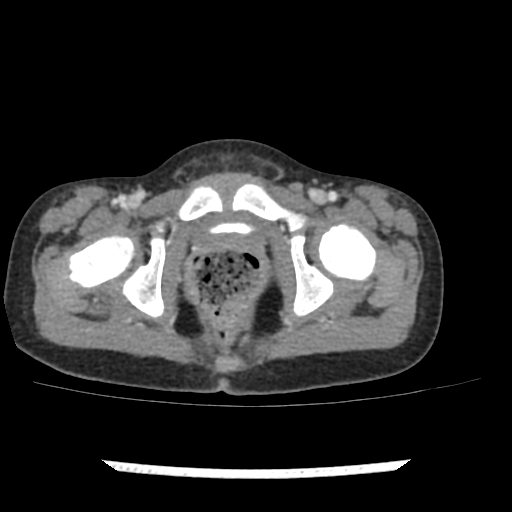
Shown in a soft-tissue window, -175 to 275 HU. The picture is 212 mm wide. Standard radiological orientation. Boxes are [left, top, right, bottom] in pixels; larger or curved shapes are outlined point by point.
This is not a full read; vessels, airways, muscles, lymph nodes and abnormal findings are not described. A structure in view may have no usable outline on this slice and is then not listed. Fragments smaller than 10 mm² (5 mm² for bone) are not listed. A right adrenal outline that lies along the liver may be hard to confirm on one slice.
CT, axial slice, girl aged 3, contrast-enhanced.
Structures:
Urinary bladder: outline 232,213 245,214 252,217 260,225 264,236 258,241 223,239 198,240 195,238 194,232 204,220 213,216
Rectum: outline 214,246 241,246 255,250 266,257 271,270 249,326 230,345 223,345 207,335 185,297 182,284 182,268 187,257
Right proximal femur: outline 110,235 125,235 132,241 135,251 128,266 120,273 92,287 85,287 71,280 69,278 71,273 69,266 70,256 100,238
Left proximal femur: outline 340,224 356,228 364,235 373,248 375,252 375,265 369,277 365,279 343,277 332,272 323,263 319,252 320,240 328,229
Other bones: outline 154,238 163,240 165,251 160,283 163,311 160,315 155,317 140,310 123,293 124,283 140,266 145,266 149,262 152,251 151,241; outline 201,186 209,187 217,193 221,200 221,211 212,210 196,218 190,220 183,220 179,215 181,207 193,191; outline 245,184 253,184 260,187 281,208 302,218 303,224 299,228 292,231 290,230 288,221 284,217 269,220 247,209 233,209 233,198 238,189; outline 297,235 303,236 304,238 303,254 306,262 325,276 332,283 333,288 330,296 323,303 304,315 298,315 293,309 296,295 296,274 291,256 290,241
Skin surface: outline 217,139 258,142 313,168 384,184 404,193 423,209 434,227 441,249 443,301 436,335 417,362 395,375 375,381 286,395 244,397 150,391 86,381 52,369 20,346 1,303 1,277 16,230 31,205 62,184 88,178 139,174 189,146